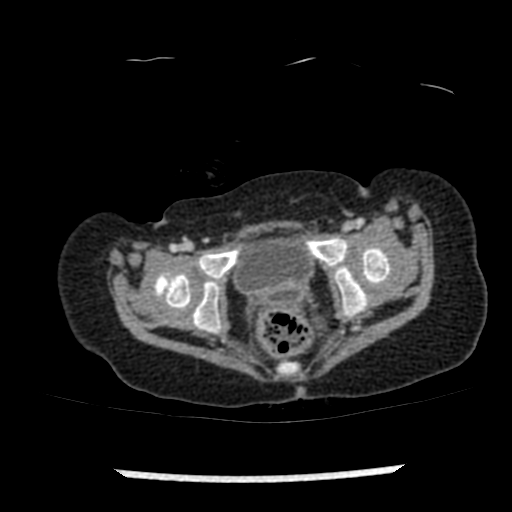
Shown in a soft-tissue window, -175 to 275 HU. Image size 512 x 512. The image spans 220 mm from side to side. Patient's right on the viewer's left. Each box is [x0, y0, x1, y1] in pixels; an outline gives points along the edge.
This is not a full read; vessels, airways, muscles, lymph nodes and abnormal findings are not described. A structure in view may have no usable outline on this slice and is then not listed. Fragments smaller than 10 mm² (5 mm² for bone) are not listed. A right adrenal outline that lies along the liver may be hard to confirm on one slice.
Axial CT, girl, younger than 2 years, with intravenous and oral contrast.
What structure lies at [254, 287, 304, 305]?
Uterus with cervix.
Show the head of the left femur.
At [362, 248, 389, 283].
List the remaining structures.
- Head of the right femur: [154, 274, 190, 307]
- Bladder: outline 291,236 300,237 311,254 313,271 307,281 250,294 243,294 234,287 234,267 248,242
- Rectum: outline 276,306 292,306 298,309 310,323 315,332 315,337 307,351 283,359 274,359 260,347 254,331 255,320 263,309
- Remaining bones: [193, 282, 221, 332]; [200, 250, 237, 277]; [278, 362, 296, 373]; [307, 239, 346, 265]; [336, 268, 365, 314]
- Body surface (skin): outline 392,169 426,172 441,178 457,192 469,214 473,229 473,263 483,289 483,314 468,351 452,365 396,387 370,393 317,394 306,399 283,398 219,405 159,395 132,384 104,355 76,334 68,318 59,287 60,259 75,230 97,214 110,213 133,224 149,224 157,228 164,224 167,210 177,202 218,197 263,176 297,171 341,174 352,180 367,196 374,178